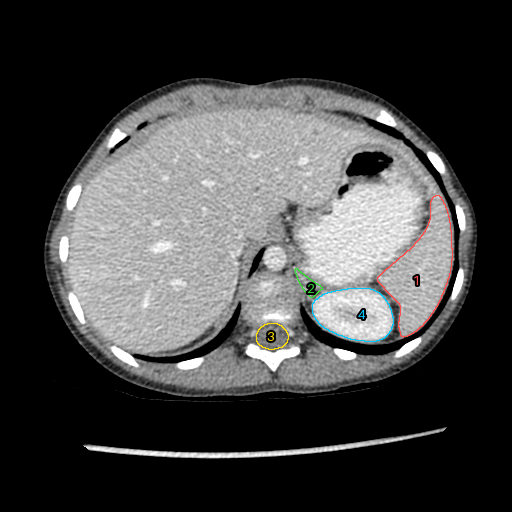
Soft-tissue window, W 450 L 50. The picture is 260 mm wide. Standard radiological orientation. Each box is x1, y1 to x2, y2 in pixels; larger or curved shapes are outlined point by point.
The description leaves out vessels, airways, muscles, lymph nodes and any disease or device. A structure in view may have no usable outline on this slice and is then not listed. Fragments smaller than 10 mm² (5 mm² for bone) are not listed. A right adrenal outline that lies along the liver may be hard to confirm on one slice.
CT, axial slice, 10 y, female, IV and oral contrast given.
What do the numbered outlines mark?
1: spleen
2: left adrenal gland
3: spinal canal
4: left kidney
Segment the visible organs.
[{"structure": "liver", "location": ["outline [249, 106, 298, 110, 390, 142, 420, 165, 435, 190, 432, 193, 415, 170, 392, 148, 373, 142, 357, 145, 345, 157, 336, 186, 324, 203, 309, 207, 288, 201, 281, 212, 268, 218, 263, 229, 245, 243, 230, 300, 196, 338, 173, 349, 153, 352, 132, 350, 113, 343, 89, 320, 70, 275, 72, 227, 84, 190, 107, 166, 167, 122, 198, 112]"], "area": "113.6 cm²"},
{"structure": "right lung", "location": ["outline [232, 319, 234, 320, 233, 327, 227, 336, 217, 346, 206, 353, 195, 357, 182, 357, 205, 346, 213, 340, 228, 325, 228, 323]"], "area": "1.1 cm²"},
{"structure": "spinal canal", "location": ["outline [267, 323, 277, 323, 286, 330, 288, 334, 288, 339, 282, 347, 268, 349, 262, 347, 257, 343, 256, 333, 261, 326]"]},
{"structure": "stomach", "location": ["outline [370, 145, 392, 151, 415, 175, 425, 197, 424, 218, 405, 248, 373, 277, 344, 286, 327, 286, 310, 277, 300, 265, 292, 234, 296, 209, 316, 210, 327, 204, 338, 189, 348, 157, 356, 149]"], "area": "32.2 cm²"},
{"structure": "left adrenal gland", "location": ["x1=294 y1=268 x2=322 y2=297"]},
{"structure": "left lung", "location": ["outline [305, 317, 307, 317, 323, 332, 346, 342, 351, 342, 353, 344, 363, 344, 366, 346, 382, 346, 387, 344, 393, 344, 396, 342, 401, 342, 401, 344, 391, 351, 387, 351, 384, 353, 358, 353, 342, 347, 334, 347, 321, 341, 311, 332, 304, 319]", "x1=379 y1=125 x2=396 y2=134", "x1=420 y1=154 x2=433 y2=171"], "area": "2.7 cm²"},
{"structure": "left kidney", "location": ["outline [347, 288, 370, 288, 385, 298, 391, 309, 393, 324, 384, 338, 376, 341, 350, 339, 329, 331, 315, 319, 312, 313, 312, 303, 315, 299, 324, 293]"], "area": "9.0 cm²"},
{"structure": "spleen", "location": ["outline [435, 195, 443, 200, 450, 222, 450, 273, 441, 298, 429, 318, 416, 331, 403, 337, 398, 327, 400, 306, 377, 281, 377, 277, 423, 233, 430, 218, 430, 201]"], "area": "14.0 cm²"},
{"structure": "bones", "location": ["x1=59 y1=236 x2=68 y2=260", "x1=66 y1=185 x2=81 y2=209", "x1=68 y1=293 x2=84 y2=322", "x1=108 y1=129 x2=125 y2=146", "x1=112 y1=346 x2=137 y2=366", "x1=178 y1=358 x2=201 y2=369", "outline [250, 344, 253, 344, 262, 350, 267, 350, 270, 352, 285, 350, 293, 347, 297, 347, 299, 349, 299, 352, 292, 357, 284, 358, 275, 369, 272, 369, 263, 360, 252, 357, 246, 352]", "x1=264 y1=314 x2=283 y2=320", "x1=335 y1=349 x2=355 y2=359", "x1=377 y1=110 x2=395 y2=125", "x1=396 y1=338 x2=420 y2=357", "x1=428 y1=152 x2=444 y2=172", "x1=452 y1=270 x2=463 y2=298", "x1=456 y1=206 x2=465 y2=229"]},
{"structure": "skin surface", "location": ["outline [191, 78, 248, 84, 286, 78, 317, 78, 349, 84, 391, 104, 439, 150, 473, 211, 475, 252, 467, 291, 455, 317, 438, 342, 419, 361, 385, 379, 323, 395, 273, 392, 182, 397, 151, 391, 122, 379, 81, 346, 58, 310, 45, 271, 45, 238, 56, 200, 82, 156, 116, 114, 148, 92]"]}]